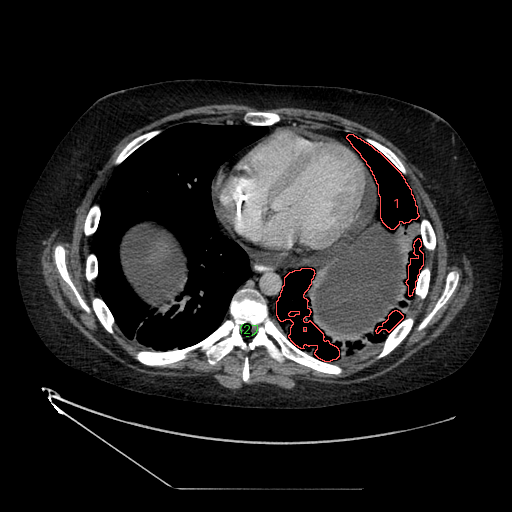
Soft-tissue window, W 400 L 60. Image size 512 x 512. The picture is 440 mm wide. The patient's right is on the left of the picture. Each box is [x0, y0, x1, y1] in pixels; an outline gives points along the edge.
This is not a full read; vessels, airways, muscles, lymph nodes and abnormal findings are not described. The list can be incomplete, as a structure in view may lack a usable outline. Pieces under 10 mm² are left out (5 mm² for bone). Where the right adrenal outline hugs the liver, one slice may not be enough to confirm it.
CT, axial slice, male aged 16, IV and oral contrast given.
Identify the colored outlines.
1: left lung
2: vertebral canal
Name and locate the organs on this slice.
- Right lung: outline 180,124 264,126 266,131 226,159 215,171 210,186 216,224 212,231 233,241 247,255 249,276 233,292 223,318 206,337 185,347 155,349 138,340 138,330 148,318 146,316 130,338 104,300 98,287 95,241 102,215 102,198 116,169 148,141 with a hole 145,217 167,224 177,234 188,255 190,274 184,292 192,298 171,320 154,316 147,309 131,291 119,267 117,244 121,234 132,223 with a hole 201,289 204,291 203,297 198,294 with a hole 198,304 201,307 194,314 193,309; [164, 310, 173, 317]
- Liver: [142, 231, 168, 265]
- Heart: outline 281,127 312,140 343,144 356,154 364,168 364,193 358,213 334,242 317,251 280,250 251,243 231,228 222,211 220,188 229,170 258,141
- Vertebral canal: [240, 323, 257, 336]
- Esophagus: [253, 263, 273, 272]
- Left lung: outline 301,268 311,268 315,273 311,284 303,295 308,300 307,307 311,311 309,316 306,316 303,320 305,322 310,320 323,333 323,339 325,341 328,340 338,348 339,356 336,359 324,361 318,358 314,354 317,348 316,345 308,346 305,344 304,348 295,345 288,337 293,323 289,319 280,321 276,315 276,301 284,284 284,277 289,272; outline 348,134 353,134 371,145 401,173 411,189 417,206 419,216 416,219 405,223 400,221 394,229 390,229 382,222 380,218 378,185 366,162 346,138; outline 394,310 399,311 403,315 403,318 389,332 385,329 382,329 378,333 376,333 375,330 377,327 381,326 382,323 388,318 388,315; outline 417,238 419,238 421,241 421,246 419,249 423,253 423,265 419,270 419,274 417,276 415,288 413,290 412,295 409,296 408,286 405,282 408,278 408,265 410,263 410,258 418,257 413,253 413,244
- Bone: outline 58,246 61,246 65,251 65,266 69,278 80,297 88,307 88,312 80,305 74,292 58,271 54,256 55,249; [84, 206, 99, 234]; [86, 255, 97, 280]; outline 97,298 105,304 113,318 111,325 112,330 110,332 104,327 93,309 93,301; outline 156,131 156,134 144,141 124,159 119,162 116,162 122,150 130,142 140,136; outline 233,300 239,302 263,300 269,313 268,319 291,344 321,362 337,366 339,373 319,372 284,355 281,356 280,361 272,356 265,345 257,345 250,349 248,345 259,328 264,326 264,320 255,324 247,320 240,324 239,334 246,347 243,349 234,345 218,363 213,365 208,362 206,350 201,346 186,352 183,359 172,364 148,365 138,359 138,354 143,351 167,352 188,348 207,338 226,321 230,320 234,323 234,316 230,312; [242, 358, 249, 381]; [244, 111, 279, 125]; outline 368,140 377,142 391,151 401,162 405,171 403,172 400,170 386,155 370,143; outline 409,318 412,321 412,325 405,337 391,351 379,357 384,348 388,336 403,321; [416, 269, 430, 298]; outline 451,272 455,272 458,277 455,289 446,302 433,315 427,324 421,329 418,329 420,324 433,310 435,305 442,296 446,286 447,276; [419, 220, 436, 249]
- Body surface (skin): outline 197,78 335,86 380,94 425,108 455,130 485,183 503,239 503,269 495,311 478,346 456,371 425,387 390,397 318,409 242,409 127,391 67,365 43,343 28,318 20,293 16,236 26,200 48,160 73,124 103,96 135,86